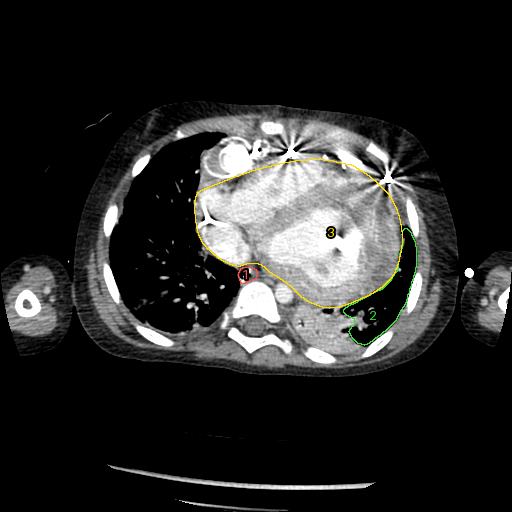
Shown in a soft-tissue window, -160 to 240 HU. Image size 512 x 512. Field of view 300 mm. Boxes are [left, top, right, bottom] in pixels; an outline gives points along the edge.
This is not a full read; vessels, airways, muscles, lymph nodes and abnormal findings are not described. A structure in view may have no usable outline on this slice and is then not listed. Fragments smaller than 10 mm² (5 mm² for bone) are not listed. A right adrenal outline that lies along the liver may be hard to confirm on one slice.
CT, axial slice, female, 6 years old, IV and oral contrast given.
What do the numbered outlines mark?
1: esophagus
2: left lung
3: heart
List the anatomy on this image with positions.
- Right lung: outline 206,131 219,132 222,136 200,158 199,182 193,202 195,229 203,249 236,270 239,288 228,306 209,325 196,324 179,332 163,331 138,319 125,305 110,266 110,237 130,184 153,155 172,141
- Heart: outline 307,159 333,160 363,171 389,194 400,219 402,245 392,277 373,293 339,307 322,307 307,301 260,264 236,266 221,260 202,243 196,228 194,200 200,190 251,170
- Esophagus: [238, 267, 257, 283]
- Vertebral canal: [243, 315, 265, 335]
- Left lung: outline 404,228 411,232 416,246 416,267 406,302 396,320 385,331 367,344 357,343 348,331 353,325 354,319 346,315 343,309 381,289 391,279 398,268 399,253 403,241 401,234
- Bone: [15, 289, 40, 317]; outline 105,264 109,267 117,288 117,302 113,299 110,294 104,279 103,270; [104, 206, 117, 235]; [132, 155, 149, 175]; outline 138,326 153,330 168,339 172,343 168,346 157,344 142,335 137,328; outline 232,328 235,328 242,335 250,338 261,338 266,335 272,334 282,342 287,341 291,348 287,352 282,347 271,343 262,345 253,351 249,352 240,343 228,335; [233, 282, 279, 321]; [262, 122, 282, 134]; [306, 347, 334, 363]; outline 389,331 391,332 391,337 388,342 371,355 364,356 363,354 368,347 379,337; [366, 142, 387, 162]; [406, 200, 418, 235]; outline 417,273 420,275 422,280 421,288 417,301 412,310 409,312 407,310 408,297 412,287 412,283; [498, 288, 509, 311]
- Body surface (skin): outline 188,100 234,105 278,104 316,111 346,112 384,120 406,130 427,153 451,211 457,238 457,300 460,300 471,277 479,284 484,281 484,273 479,268 484,260 497,252 509,250 511,253 510,304 495,338 491,341 477,339 456,313 437,338 416,357 380,371 347,377 256,375 215,366 128,359 109,353 77,326 46,351 23,351 16,342 1,300 1,271 30,254 68,260 74,251 80,217 90,189 116,141 147,112